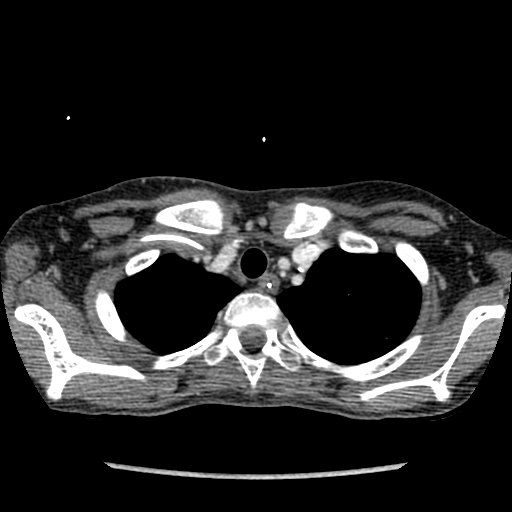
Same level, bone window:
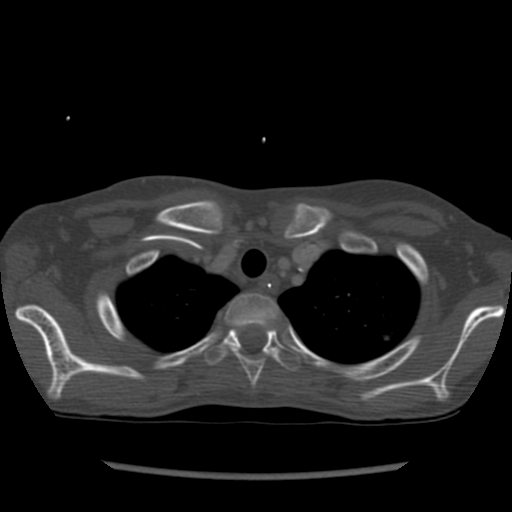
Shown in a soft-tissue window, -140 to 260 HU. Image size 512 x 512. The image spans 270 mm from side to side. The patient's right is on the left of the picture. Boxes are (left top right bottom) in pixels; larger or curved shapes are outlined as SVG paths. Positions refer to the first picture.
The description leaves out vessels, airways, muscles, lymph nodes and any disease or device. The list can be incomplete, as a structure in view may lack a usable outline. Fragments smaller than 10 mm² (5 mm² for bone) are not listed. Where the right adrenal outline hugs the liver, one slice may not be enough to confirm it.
Transverse CT slice, 12-year-old male, with intravenous contrast.
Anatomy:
Spinal canal: outline M248 328H257L262 331L265 338L261 346L248 347L241 342L240 334Z
Right lung: outline M168 254L200 266L207 274L226 278L239 290L217 310L211 326L200 339L166 353L153 349L128 330L116 306V289L121 282Z; 21.6 cm²
Left lung: outline M334 249L348 254L394 256L419 285V308L407 334L388 351L359 363H339L314 352L300 338L280 306V295L289 288L300 286L314 263L325 252Z; 32.6 cm²
Esophagus: (260 273 279 293)
Bones: outline M27 304H35L55 318L64 333L69 348L77 356L94 363L128 366L141 374L143 378L82 372L73 375L64 384L58 398L51 397L47 390L52 372L41 336L31 325L20 321L14 314L19 306Z; outline M100 293H105L113 304L123 328V340L115 338L104 327L100 320L96 309V300Z; outline M150 250L159 251L154 261L138 271L128 274L126 272L125 267L128 262L132 258L141 253Z; outline M232 328L237 330V337L241 345L239 352L242 355L253 360L264 358L263 367L253 386L239 359L229 348L227 353L215 365H208L205 362L204 359L208 351L206 348L200 353L191 355L179 365L166 368L155 367L156 362L161 357L185 350L213 332L219 333L215 339V343L220 344L228 331Z; outline M203 200L215 202L222 215L221 228L217 233L205 234L185 230L166 225L156 219L157 215L166 208L183 203Z; outline M242 294H260L272 300L278 313L269 325L275 329L277 340L281 343L284 339L292 338L287 330L289 325L307 349L327 361L336 370L375 360L415 336H420L419 343L411 355L396 368L362 381L347 377L335 371L333 367L317 366L303 360L298 365L287 368L262 351L267 341L265 332L267 329L264 326L252 323L238 327L228 323L224 318L232 301Z; outline M299 203L324 208L329 212L331 216L325 225L317 233L299 238H291L284 233L287 227L293 221L295 207Z; outline M348 231L372 239L377 246V250L348 251L342 248L340 245L341 237L345 232Z; outline M483 305H501L503 307V313L500 318H489L480 322L463 343L445 378L446 389L449 392L447 397L442 400L438 399L435 392L428 385H410L385 391L366 400L361 398L360 394L375 388L387 384L419 379L437 371L453 353L460 338L467 315L474 308Z; outline M399 243L408 244L415 249L423 258L427 267L428 275L427 280L424 283L415 275L397 254L396 247Z
Skin surface: outline M148 176L198 178L252 190L325 186L363 180L395 181L426 190L485 226L509 236L510 301L491 355L471 393L447 413L386 420L348 419L296 407L213 404L148 417H89L52 407L24 364L1 301V234L34 207Z